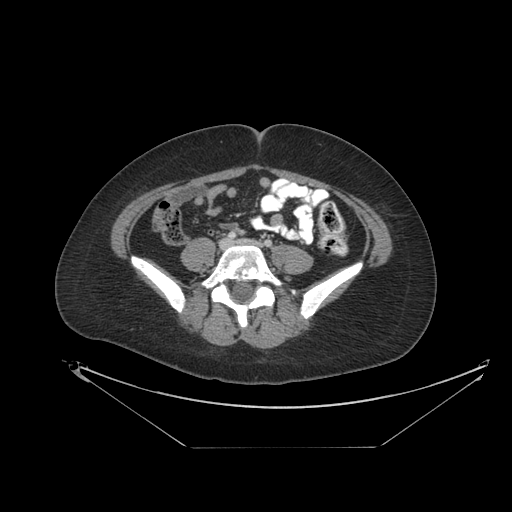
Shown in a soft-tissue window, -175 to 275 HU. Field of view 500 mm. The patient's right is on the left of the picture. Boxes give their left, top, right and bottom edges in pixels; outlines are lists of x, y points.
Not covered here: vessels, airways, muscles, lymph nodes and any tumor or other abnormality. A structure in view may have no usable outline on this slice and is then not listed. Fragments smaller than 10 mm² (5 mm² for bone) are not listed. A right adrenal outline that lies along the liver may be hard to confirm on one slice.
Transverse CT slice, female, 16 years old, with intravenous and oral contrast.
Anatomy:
[{"structure": "small intestine", "location": ["outline (220, 183) (226, 184) (229, 188) (233, 187) (236, 192) (233, 197) (229, 197) (224, 190) (213, 199) (212, 206) (214, 208) (220, 207) (219, 211) (214, 216) (206, 215) (204, 213) (207, 210) (207, 198) (205, 196) (203, 198) (203, 203) (200, 205) (195, 204) (192, 199) (178, 205) (166, 197) (180, 190) (194, 186) (204, 185) (208, 188) (211, 188)", "outline (230, 222) (236, 222) (238, 226) (245, 231) (245, 233) (243, 235) (239, 235) (231, 229) (223, 229) (219, 226) (219, 224) (221, 223)", "outline (263, 176) (268, 178) (270, 182) (277, 178) (283, 178) (295, 182) (298, 186) (307, 186) (311, 189) (320, 188) (329, 193) (329, 196) (320, 201) (312, 211) (314, 223) (312, 228) (313, 240) (309, 245) (301, 244) (296, 239) (288, 239) (278, 232) (266, 229) (256, 231) (253, 229) (248, 220) (258, 214) (261, 215) (267, 225) (270, 224) (270, 217) (280, 214) (287, 229) (298, 228) (298, 221) (293, 214) (293, 210) (300, 206) (302, 201) (297, 197) (288, 197) (279, 211) (263, 213) (260, 210) (260, 200) (269, 190) (266, 186) (259, 184) (260, 178)"], "area": "38.0 cm²"},
{"structure": "large intestine", "location": ["left=152, top=199, right=188, bottom=245", "left=207, top=229, right=214, bottom=235", "left=317, top=200, right=347, bottom=255"], "area": "24.1 cm²"},
{"structure": "bones", "location": ["outline (132, 257) (139, 258) (151, 264) (179, 287) (184, 298) (183, 307) (181, 311) (178, 311) (173, 307) (165, 294) (139, 268) (132, 263)", "outline (242, 245) (252, 245) (260, 250) (268, 269) (279, 281) (279, 284) (277, 285) (269, 280) (259, 280) (255, 278) (243, 279) (238, 276) (236, 278) (226, 278) (218, 281) (211, 287) (204, 285) (203, 282) (213, 273) (224, 252) (231, 246)", "outline (222, 285) (225, 287) (228, 296) (235, 304) (244, 305) (246, 307) (247, 324) (244, 327) (242, 327) (238, 321) (237, 313) (234, 309) (222, 302) (213, 301) (211, 296) (213, 289)", "left=249, top=286, right=274, bottom=308", "outline (358, 263) (361, 264) (361, 267) (357, 273) (334, 288) (322, 300) (311, 315) (306, 318) (302, 315) (301, 309) (304, 300) (304, 295) (309, 290) (341, 271)"]},
{"structure": "skin surface", "location": ["outline (221, 124) (242, 124) (256, 129) (275, 124) (316, 128) (353, 144) (396, 180) (425, 227) (437, 277) (435, 304) (429, 323) (419, 340) (403, 356) (376, 367) (322, 379) (280, 385) (243, 385) (183, 373) (117, 345) (84, 337) (64, 322) (54, 293) (56, 269) (70, 234) (96, 193) (127, 164) (155, 146) (187, 132)"]}]